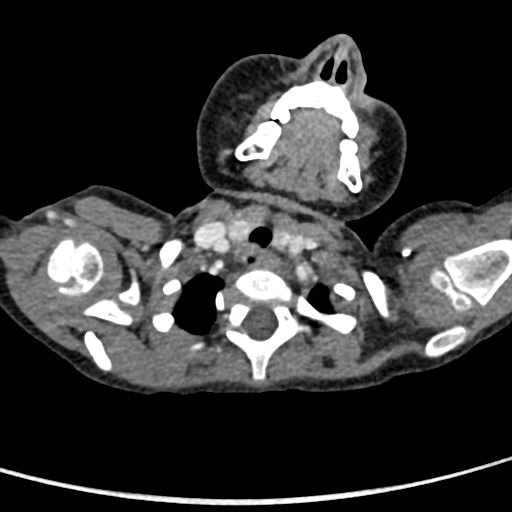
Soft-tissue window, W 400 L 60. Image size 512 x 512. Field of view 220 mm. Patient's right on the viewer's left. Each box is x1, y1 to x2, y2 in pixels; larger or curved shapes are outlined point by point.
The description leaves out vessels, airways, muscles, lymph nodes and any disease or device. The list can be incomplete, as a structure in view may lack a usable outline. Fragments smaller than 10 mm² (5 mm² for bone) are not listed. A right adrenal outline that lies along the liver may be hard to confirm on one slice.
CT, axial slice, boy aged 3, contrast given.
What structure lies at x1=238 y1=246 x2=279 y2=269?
Esophagus.
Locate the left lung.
At x1=310 y1=286 x2=328 y2=311.
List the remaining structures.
Right lung: x1=174 y1=274 x2=221 y2=333; area 3.4 cm²
Vertebral canal: x1=248 y1=311 x2=272 y2=335
Bone: x1=48 y1=240 x2=105 y2=294; x1=84 y1=331 x2=111 y2=369; outline [102, 300, 112, 301, 122, 312, 127, 314, 131, 318, 131, 321, 128, 324, 116, 323, 108, 319, 94, 315, 88, 315, 85, 313, 85, 311, 88, 308]; x1=119 y1=282 x2=139 y2=304; x1=153 y1=313 x2=173 y2=331; x1=160 y1=240 x2=181 y2=267; x1=164 y1=281 x2=179 y2=292; x1=217 y1=296 x2=221 y2=308; outline [278, 306, 287, 308, 297, 325, 302, 328, 280, 344, 271, 353, 264, 368, 263, 377, 255, 378, 251, 359, 241, 347, 227, 336, 226, 333, 228, 330, 238, 332, 245, 334, 255, 341, 265, 341, 269, 339, 279, 325, 274, 311, 274, 309]; x1=229 y1=304 x2=248 y2=325; x1=235 y1=121 x2=281 y2=160; x1=236 y1=270 x2=290 y2=300; outline [315, 81, 322, 81, 330, 86, 342, 87, 344, 95, 349, 102, 350, 109, 356, 117, 358, 123, 358, 130, 356, 134, 350, 139, 357, 146, 357, 150, 355, 155, 358, 159, 359, 178, 361, 181, 361, 188, 357, 192, 353, 192, 344, 182, 338, 179, 337, 177, 341, 157, 341, 151, 339, 148, 340, 142, 344, 139, 349, 140, 351, 138, 342, 130, 341, 128, 342, 120, 339, 117, 328, 113, 323, 107, 315, 108, 301, 106, 290, 108, 288, 110, 290, 114, 290, 118, 285, 123, 282, 123, 278, 119, 272, 119, 270, 116, 270, 113, 275, 103, 286, 92, 293, 87, 303, 86]; outline [300, 297, 302, 297, 317, 312, 322, 315, 329, 316, 335, 314, 344, 314, 352, 317, 355, 320, 355, 324, 348, 332, 343, 333, 321, 319, 317, 319, 300, 313, 297, 308, 298, 299]; x1=334 y1=283 x2=354 y2=300; outline [366, 272, 370, 272, 376, 275, 384, 287, 385, 303, 387, 310, 387, 315, 385, 316, 380, 312, 374, 303, 365, 284, 364, 274]; x1=426 y1=327 x2=465 y2=355; outline [434, 271, 443, 273, 449, 279, 452, 289, 455, 292, 464, 295, 470, 301, 469, 305, 466, 304, 464, 306, 457, 308, 454, 305, 452, 298, 447, 293, 439, 292, 434, 289, 429, 283, 430, 274]; outline [497, 240, 510, 240, 510, 274, 483, 305, 471, 294, 462, 291, 455, 285, 445, 266, 445, 262, 448, 258]
Body surface (skin): outline [333, 38, 344, 38, 352, 43, 369, 87, 397, 113, 406, 135, 405, 163, 397, 189, 386, 208, 365, 223, 367, 232, 376, 231, 391, 216, 422, 204, 439, 200, 480, 201, 510, 188, 509, 328, 443, 366, 364, 389, 138, 394, 90, 379, 1, 313, 1, 215, 25, 214, 95, 186, 115, 188, 166, 209, 187, 206, 202, 191, 196, 152, 197, 123, 206, 97, 220, 75, 248, 56, 301, 54]